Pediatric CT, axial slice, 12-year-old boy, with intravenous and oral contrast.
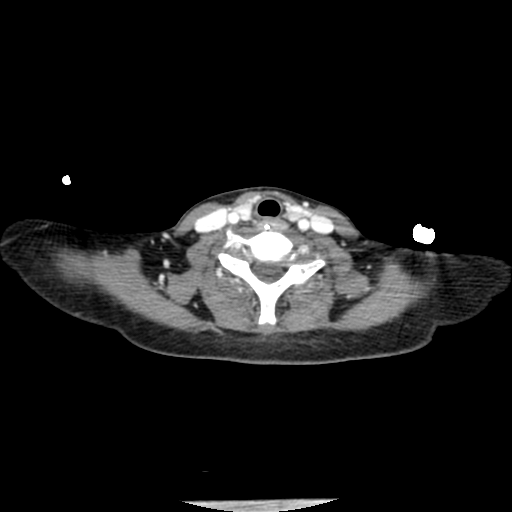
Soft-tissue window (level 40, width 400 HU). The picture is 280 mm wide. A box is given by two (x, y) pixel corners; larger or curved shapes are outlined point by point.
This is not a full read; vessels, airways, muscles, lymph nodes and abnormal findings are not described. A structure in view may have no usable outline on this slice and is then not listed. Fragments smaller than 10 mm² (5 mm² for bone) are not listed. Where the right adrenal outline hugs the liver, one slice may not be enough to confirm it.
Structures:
| Label | Position |
|---|---|
| Spinal canal | (253, 262)-(282, 282) |
| Esophagus | (263, 223)-(271, 230) |
| Bones | outline (221, 253) (246, 261) (250, 271) (260, 281) (266, 284) (276, 282) (292, 265) (308, 264) (319, 259) (322, 260) (324, 264) (303, 282) (291, 283) (275, 300) (275, 322) (272, 324) (269, 322) (261, 324) (258, 322) (261, 310) (258, 294) (242, 276) (230, 271) (222, 265) (218, 257); outline (228, 230) (244, 239) (249, 239) (263, 231) (277, 232) (288, 239) (291, 242) (292, 246) (288, 252) (283, 254) (276, 260) (261, 260) (254, 254) (250, 246) (246, 243) (243, 243) (238, 247) (233, 244) (226, 246) (226, 243) (228, 241) |
| Skin surface | outline (264, 172) (273, 174) (289, 189) (338, 209) (362, 232) (376, 240) (403, 245) (415, 251) (439, 249) (490, 255) (509, 261) (510, 287) (478, 314) (441, 329) (422, 347) (408, 353) (325, 364) (268, 365) (176, 357) (143, 349) (110, 329) (58, 309) (1, 264) (1, 230) (14, 222) (38, 218) (110, 232) (154, 231) (171, 225) (198, 202) (239, 188) |